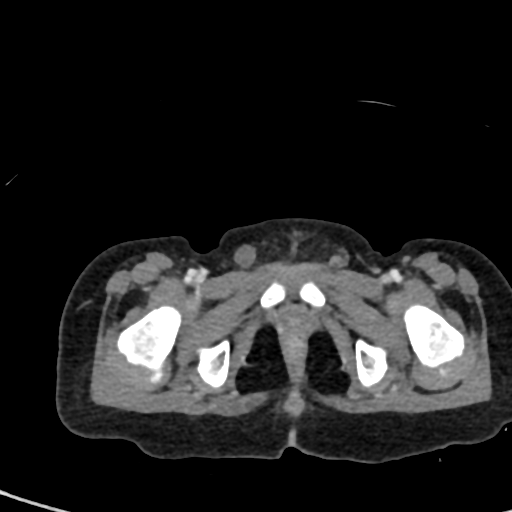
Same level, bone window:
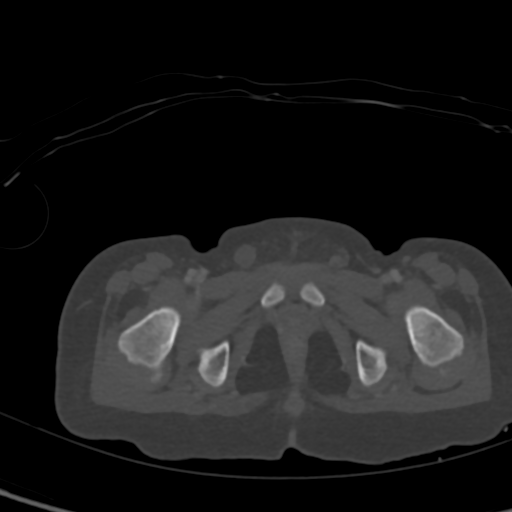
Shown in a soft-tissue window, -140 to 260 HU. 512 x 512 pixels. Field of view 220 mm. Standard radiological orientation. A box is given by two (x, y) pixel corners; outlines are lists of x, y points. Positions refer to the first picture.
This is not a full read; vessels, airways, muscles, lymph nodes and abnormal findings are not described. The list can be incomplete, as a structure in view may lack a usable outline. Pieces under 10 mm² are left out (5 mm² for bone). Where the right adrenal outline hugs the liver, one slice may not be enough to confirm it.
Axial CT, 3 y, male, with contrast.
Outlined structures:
[{"structure": "rectum", "location": ["(282, 334)-(306, 381)"]},
{"structure": "prostate", "location": ["(285, 314)-(303, 332)"]},
{"structure": "gonad (testis)", "location": ["(233, 247)-(254, 268)"]},
{"structure": "right proximal femur", "location": ["outline (164, 305) (171, 306) (178, 311) (180, 316) (179, 327) (173, 345) (164, 358) (162, 366) (157, 373) (151, 375) (139, 364) (125, 359) (119, 350) (119, 338) (126, 328) (139, 321) (152, 310)"]},
{"structure": "left proximal femur", "location": ["outline (414, 305) (422, 305) (429, 308) (459, 332) (463, 341) (461, 353) (451, 361) (444, 362) (435, 367) (428, 367) (420, 361) (412, 347) (404, 322) (406, 310)"]},
{"structure": "other bones", "location": ["(152, 372)-(161, 381)", "(198, 341)-(229, 387)", "(261, 283)-(284, 307)", "(300, 283)-(324, 306)", "(356, 340)-(387, 386)"]},
{"structure": "outer skin contour", "location": ["outline (279, 218) (335, 222) (351, 228) (385, 250) (414, 240) (433, 238) (460, 242) (487, 257) (510, 278) (511, 285) (510, 427) (479, 443) (397, 461) (364, 464) (296, 452) (267, 459) (161, 459) (121, 441) (83, 437) (64, 424) (55, 398) (60, 319) (74, 283) (93, 259) (117, 244) (143, 238) (171, 236) (196, 246) (209, 246) (235, 228)"]}]